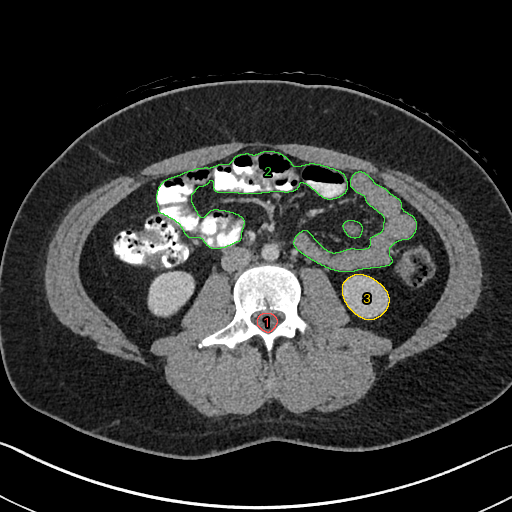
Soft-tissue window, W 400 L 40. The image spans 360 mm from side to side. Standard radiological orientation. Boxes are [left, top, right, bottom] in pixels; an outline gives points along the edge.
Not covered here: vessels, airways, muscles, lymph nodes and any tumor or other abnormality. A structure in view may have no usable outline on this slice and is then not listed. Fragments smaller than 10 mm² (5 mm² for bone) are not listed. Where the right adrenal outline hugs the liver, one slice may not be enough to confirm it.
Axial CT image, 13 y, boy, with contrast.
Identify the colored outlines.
1: vertebral canal
2: small bowel
3: left kidney
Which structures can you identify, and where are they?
Vertebral canal: [257, 313, 277, 332]
Small bowel: outline 263,151 278,152 294,166 314,163 338,170 346,178 347,189 332,199 322,197 302,182 297,189 288,192 217,192 210,180 191,195 197,213 203,217 213,209 225,210 238,214 244,220 240,240 220,248 209,247 199,237 188,237 177,222 158,211 156,194 164,180 196,168 228,164 240,154 254,155; outline 358,171 367,174 376,184 398,198 403,210 414,217 416,229 410,238 399,240 389,248 392,259 389,265 338,271 310,259 296,249 293,241 299,232 307,230 325,249 333,253 350,248 364,249 369,246 370,237 382,230 384,218 366,202 363,195 350,186 352,175; [342, 220, 362, 238]
Large bowel: outline 155,213 175,223 191,246 191,257 183,265 155,271 150,267 128,264 118,259 114,254 113,236 125,228 141,228 145,219; [394, 243, 436, 289]
Right kidney: [146, 270, 196, 319]
Left kidney: [342, 274, 389, 319]
Bone: outline 264,266 283,268 296,279 300,289 296,313 305,324 303,330 296,327 291,337 277,335 269,349 259,334 238,341 232,347 224,343 200,347 199,344 205,338 233,320 236,313 234,287 240,276 248,270 with a hole 259,310 280,310 286,318 271,333 266,334 250,321 250,315
Body surface (skin): outline 240,78 285,79 357,88 424,117 457,140 485,167 511,209 510,389 455,423 391,447 338,451 287,441 266,441 199,459 159,457 100,441 37,411 20,398 1,366 0,259 14,218 33,184 79,136 114,111 148,94 175,86